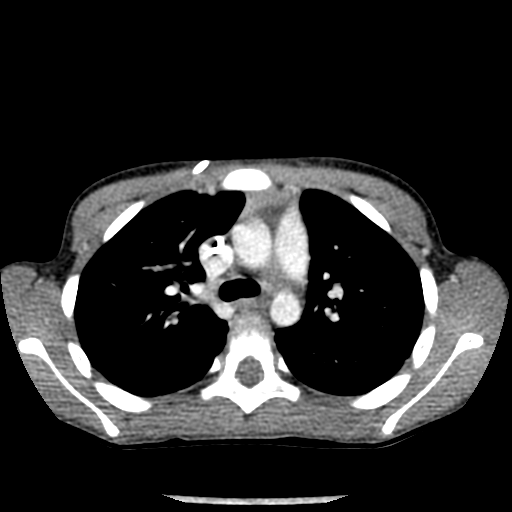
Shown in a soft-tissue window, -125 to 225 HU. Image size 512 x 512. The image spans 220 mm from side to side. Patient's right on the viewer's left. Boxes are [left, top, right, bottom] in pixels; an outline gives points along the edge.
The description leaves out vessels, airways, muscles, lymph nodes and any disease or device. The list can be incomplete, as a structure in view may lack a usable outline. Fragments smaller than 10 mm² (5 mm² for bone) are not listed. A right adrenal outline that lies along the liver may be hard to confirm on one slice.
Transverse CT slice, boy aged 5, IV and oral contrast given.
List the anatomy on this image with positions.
| Label | Position |
|---|---|
| Right lung | outline 184,191 211,197 222,192 239,192 244,202 225,232 210,235 197,246 197,259 204,273 202,279 190,282 184,277 184,270 192,263 190,260 156,263 143,268 152,272 180,268 163,293 177,296 180,303 189,307 200,305 209,308 227,325 225,342 206,372 193,383 167,393 138,395 108,379 92,364 82,347 74,313 78,286 82,272 94,255 134,217 159,200 with a hole 194,228 196,231 179,253 177,244 with a hole 177,309 180,312 178,323 164,329 163,320 |
| Esophagus | [232, 294, 270, 312] |
| Spinal canal | [235, 359, 262, 385] |
| Thymus | [244, 190, 291, 214] |
| Left lung | outline 307,190 319,190 339,198 384,231 411,260 419,276 423,313 413,346 390,377 363,393 341,395 308,385 293,374 276,343 276,331 296,324 306,307 312,255 300,199 with a hole 335,281 344,288 344,296 339,301 326,295 with a hole 334,304 340,314 340,319 334,323 323,314 324,307 |
| Bones | outline 31,337 36,338 41,342 48,357 61,376 80,395 99,409 117,428 118,432 116,435 110,435 106,431 98,415 62,383 46,361 36,354 25,353 20,349 20,341; [61, 277, 78, 316]; [68, 344, 90, 377]; outline 99,383 119,388 146,403 148,407 141,411 128,411 121,409 105,399 97,390 96,386; outline 137,203 142,204 139,210 115,233 109,238 105,239 105,231 114,220 130,206; outline 254,334 267,340 273,356 274,371 280,380 299,391 297,398 292,400 287,397 271,397 249,412 244,411 228,397 213,395 204,399 202,391 214,384 223,373 225,359 230,351 232,340 243,335 249,338 with a hole 247,355 252,355 258,359 264,371 264,379 252,388 242,386 233,376 238,362; [223, 169, 269, 189]; [351, 197, 388, 229]; outline 402,375 408,376 408,381 403,389 389,401 377,407 369,409 359,408 355,406 356,402 382,384 395,377; outline 465,333 474,333 480,335 483,341 482,344 479,347 466,349 460,352 451,361 439,379 420,398 402,413 395,423 393,429 389,433 384,433 382,428 386,420 392,414 414,398 436,376 451,356 460,337; [413, 327, 434, 367]; [420, 270, 438, 312] |
| Skin surface | outline 286,156 346,158 377,166 398,176 420,195 442,237 452,248 483,260 504,280 510,291 510,302 487,364 464,402 436,421 399,437 370,444 262,439 170,441 119,446 77,429 60,418 38,390 16,345 1,305 4,301 1,269 17,262 49,256 58,246 75,200 90,185 115,172 172,160 |